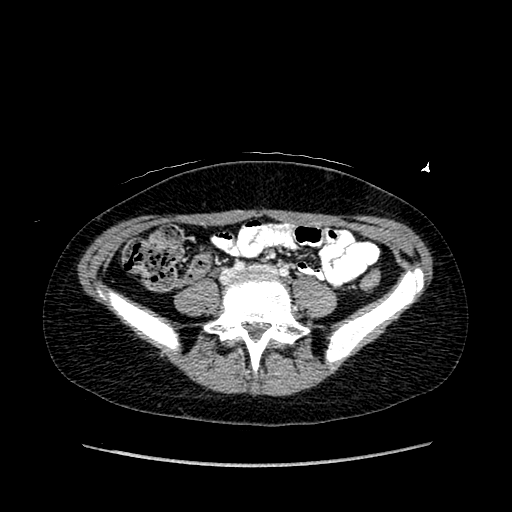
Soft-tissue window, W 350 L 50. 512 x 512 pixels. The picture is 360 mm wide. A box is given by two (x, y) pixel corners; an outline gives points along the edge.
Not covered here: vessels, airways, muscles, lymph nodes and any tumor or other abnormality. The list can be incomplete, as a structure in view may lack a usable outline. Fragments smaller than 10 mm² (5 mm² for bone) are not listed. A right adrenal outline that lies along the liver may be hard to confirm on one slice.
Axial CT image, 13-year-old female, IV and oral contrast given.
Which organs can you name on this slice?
Large intestine and small intestine.
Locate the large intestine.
Outline (164, 224) (174, 224) (184, 231) (184, 254) (175, 265) (179, 278) (199, 252) (208, 253) (211, 266) (204, 276) (186, 286) (151, 291) (144, 286) (137, 275) (123, 268) (122, 251) (131, 238) (143, 239) (151, 231); (358, 267)-(381, 291).
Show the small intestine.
Outline (253, 219) (266, 223) (346, 229) (357, 241) (374, 243) (379, 248) (379, 257) (354, 279) (334, 286) (296, 267) (296, 262) (303, 261) (311, 268) (318, 269) (321, 266) (318, 247) (303, 246) (292, 250) (284, 246) (268, 246) (255, 257) (247, 258) (226, 253) (212, 241) (211, 235) (216, 232) (229, 232) (235, 236) (243, 224).
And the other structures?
Skeleton: outline (111, 293) (117, 295) (152, 317) (157, 318) (169, 327) (174, 334) (177, 344) (172, 348) (169, 347) (151, 338) (141, 330) (130, 324) (112, 305) (110, 297); outline (254, 281) (281, 284) (289, 296) (289, 312) (292, 317) (299, 325) (309, 330) (292, 343) (270, 338) (260, 354) (256, 369) (252, 366) (247, 344) (241, 336) (222, 340) (217, 333) (211, 333) (204, 328) (224, 313) (224, 293) (228, 289) with a hole (246, 321) (268, 322) (271, 327) (254, 342) (241, 325); outline (416, 269) (421, 271) (423, 281) (421, 289) (415, 292) (411, 301) (388, 319) (375, 326) (347, 355) (330, 361) (327, 357) (327, 352) (334, 333) (343, 325) (371, 311) (387, 299) (404, 276) (408, 272) (413, 273)
Outer skin contour: outline (255, 158) (297, 160) (337, 168) (401, 198) (436, 227) (459, 269) (468, 312) (463, 350) (454, 369) (441, 384) (393, 407) (359, 417) (311, 425) (263, 427) (207, 423) (126, 409) (83, 390) (61, 373) (46, 345) (42, 310) (52, 271) (73, 236) (100, 213) (176, 172)